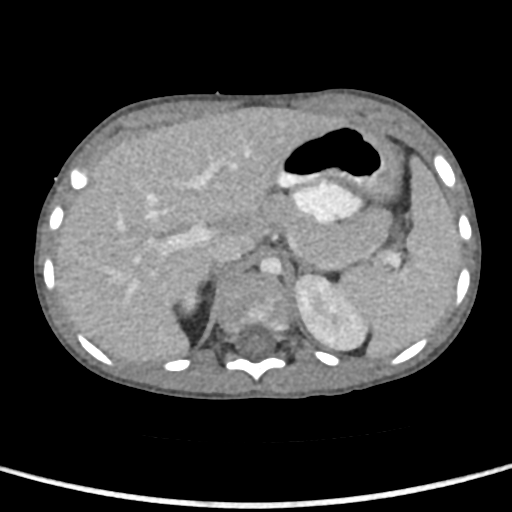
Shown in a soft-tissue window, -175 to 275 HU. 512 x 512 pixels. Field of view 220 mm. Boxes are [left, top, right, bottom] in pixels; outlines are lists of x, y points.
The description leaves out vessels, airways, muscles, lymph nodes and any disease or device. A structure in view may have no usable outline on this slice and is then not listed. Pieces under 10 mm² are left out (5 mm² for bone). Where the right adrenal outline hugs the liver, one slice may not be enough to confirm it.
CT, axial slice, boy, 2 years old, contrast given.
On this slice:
[{"structure": "liver", "location": ["outline 247,107 298,110 336,116 345,122 300,139 282,152 264,201 267,219 255,250 244,252 231,243 217,244 211,256 213,263 202,282 188,289 174,304 172,314 187,339 187,353 158,362 129,364 120,361 84,336 60,301 55,280 55,252 68,208 75,195 89,183 100,158 114,145 170,126"]},
{"structure": "right kidney", "location": ["[181, 289, 196, 314]"]},
{"structure": "vertebral canal", "location": ["[238, 325, 275, 360]"]},
{"structure": "pancreas", "location": ["outline 275,191 288,195 295,207 312,217 319,226 337,224 368,207 388,210 392,215 391,224 382,243 367,257 339,269 324,269 303,259 304,254 295,238 288,231 269,222 266,202"]},
{"structure": "stomach", "location": ["outline 350,123 385,136 398,147 402,161 402,185 394,205 376,205 341,180 331,177 286,188 274,184 280,158 289,148"]},
{"structure": "small bowel", "location": ["[290, 179, 367, 224]"]},
{"structure": "left adrenal", "location": ["[295, 259, 322, 275]"]},
{"structure": "left kidney", "location": ["outline 305,275 320,275 327,278 363,314 368,332 362,343 351,349 336,349 321,342 312,334 302,317 296,298 296,283"]},
{"structure": "spleen", "location": ["outline 412,154 423,162 447,204 458,244 457,273 449,301 429,330 391,353 372,357 367,352 372,336 368,319 339,288 338,281 345,270 352,268 368,267 391,275 403,269 409,257 406,238 413,227 412,175 409,168"]},
{"structure": "bone", "location": ["[44, 260, 54, 288]", "[50, 207, 63, 229]", "[71, 170, 86, 188]", "outline 79,335 81,335 97,348 111,363 105,363 93,356 80,342 78,338", "[165, 359, 189, 370]", "outline 268,358 280,359 284,362 284,364 281,367 271,367 265,370 257,378 255,378 245,370 229,369 226,365 228,362 237,359 244,359 252,363 259,363", "[316, 352, 338, 365]", "[392, 339, 425, 363]", "[434, 156, 454, 186]", "[457, 269, 469, 302]", "[459, 215, 471, 239]"]},
{"structure": "body surface (skin)", "location": ["outline 336,88 364,90 404,105 442,139 461,168 477,217 481,261 472,307 450,344 427,365 404,377 346,393 291,399 198,399 159,394 102,377 73,357 53,332 42,310 34,278 34,244 45,198 78,144 112,113 150,98"]}]